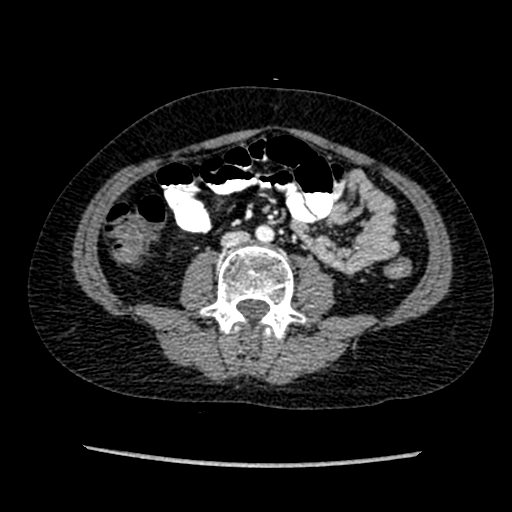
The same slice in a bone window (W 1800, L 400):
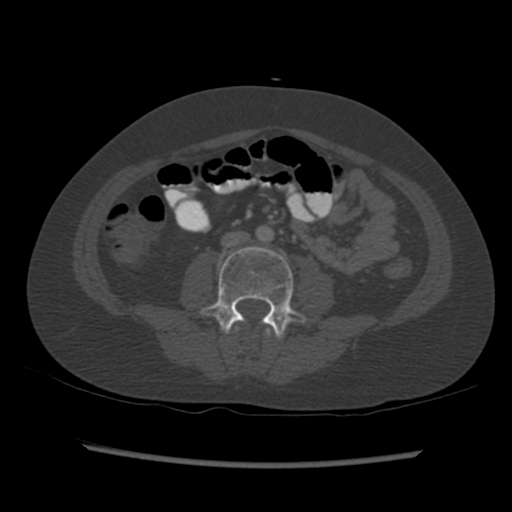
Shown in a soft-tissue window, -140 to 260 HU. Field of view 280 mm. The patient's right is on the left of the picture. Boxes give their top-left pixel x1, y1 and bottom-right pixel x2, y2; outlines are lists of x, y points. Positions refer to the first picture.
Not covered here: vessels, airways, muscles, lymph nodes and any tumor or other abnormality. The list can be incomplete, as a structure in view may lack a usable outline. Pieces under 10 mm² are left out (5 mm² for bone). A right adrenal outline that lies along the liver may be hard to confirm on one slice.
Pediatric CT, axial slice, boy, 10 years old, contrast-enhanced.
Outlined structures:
Large intestine: outline [154, 192, 159, 194, 165, 203, 165, 224, 154, 237, 148, 254, 139, 264, 131, 267, 122, 266, 112, 257, 106, 245, 103, 231, 106, 213, 118, 201, 125, 200, 134, 204, 142, 195]; outline [401, 255, 407, 257, 411, 261, 411, 274, 404, 278, 388, 278, 383, 271, 383, 267, 388, 262]; 11.8 cm²
Small intestine: outline [282, 133, 301, 139, 347, 169, 359, 167, 377, 187, 393, 198, 399, 245, 394, 256, 350, 276, 326, 265, 311, 254, 291, 229, 285, 196, 275, 189, 256, 185, 226, 195, 204, 185, 195, 193, 213, 224, 205, 234, 186, 230, 176, 222, 155, 179, 155, 172, 162, 164, 180, 162, 191, 165, 234, 146, 244, 146, 261, 137]; x1=244 y1=202 x2=253 y2=220; 51.7 cm²
Bones: outline [247, 246, 274, 251, 285, 259, 291, 271, 293, 290, 289, 304, 294, 311, 302, 312, 305, 321, 297, 325, 287, 323, 280, 338, 265, 332, 266, 325, 261, 320, 270, 307, 263, 299, 241, 299, 236, 304, 236, 309, 244, 319, 234, 322, 228, 333, 221, 329, 214, 316, 200, 312, 217, 301, 220, 266, 236, 250]
Skin surface: outline [236, 86, 312, 90, 363, 104, 410, 135, 453, 182, 483, 237, 493, 277, 493, 316, 486, 341, 471, 366, 453, 383, 420, 397, 352, 409, 294, 411, 239, 403, 181, 403, 125, 396, 92, 385, 66, 369, 45, 347, 30, 315, 28, 272, 41, 228, 64, 187, 101, 148, 152, 110, 193, 93]